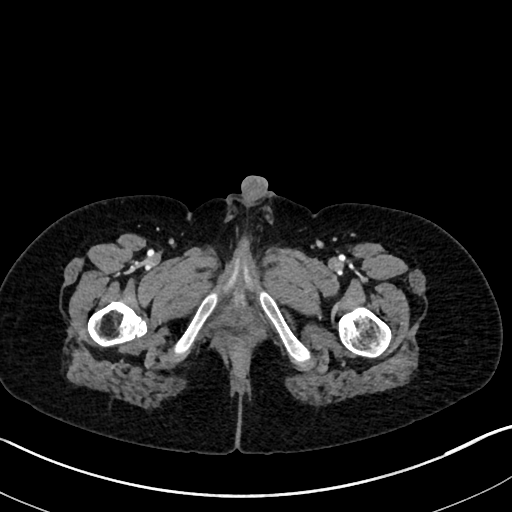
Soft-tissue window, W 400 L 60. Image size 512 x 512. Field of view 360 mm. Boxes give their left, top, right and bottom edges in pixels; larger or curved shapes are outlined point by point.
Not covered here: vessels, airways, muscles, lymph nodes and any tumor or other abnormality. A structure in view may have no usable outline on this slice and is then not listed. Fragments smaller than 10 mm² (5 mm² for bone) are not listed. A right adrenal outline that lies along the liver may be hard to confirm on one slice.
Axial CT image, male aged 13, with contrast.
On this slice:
Upper right femur: outline (112, 302) (120, 302) (138, 315) (146, 324) (145, 333) (134, 339) (111, 345) (101, 345) (97, 343) (88, 331) (89, 319)
Upper left femur: outline (360, 308) (363, 308) (378, 317) (388, 326) (391, 333) (388, 344) (383, 351) (375, 357) (368, 357) (350, 350) (340, 338) (340, 320) (344, 315)
Remaining bones: outline (212, 294) (215, 295) (215, 303) (213, 307) (204, 319) (189, 346) (184, 351) (177, 352) (175, 350) (177, 343) (188, 328) (204, 300); outline (263, 292) (273, 300) (290, 331) (309, 353) (309, 357) (307, 359) (299, 361) (289, 352) (274, 323) (262, 305) (260, 295)
Body surface (skin): outline (251, 177) (261, 178) (277, 194) (312, 210) (346, 203) (383, 206) (425, 218) (452, 236) (479, 267) (499, 310) (503, 339) (497, 366) (489, 380) (474, 394) (448, 409) (367, 441) (309, 453) (267, 455) (237, 450) (219, 456) (170, 453) (99, 437) (41, 414) (1, 387) (1, 279) (45, 229) (78, 208) (121, 196) (153, 194) (172, 198) (187, 206) (197, 206) (233, 193)